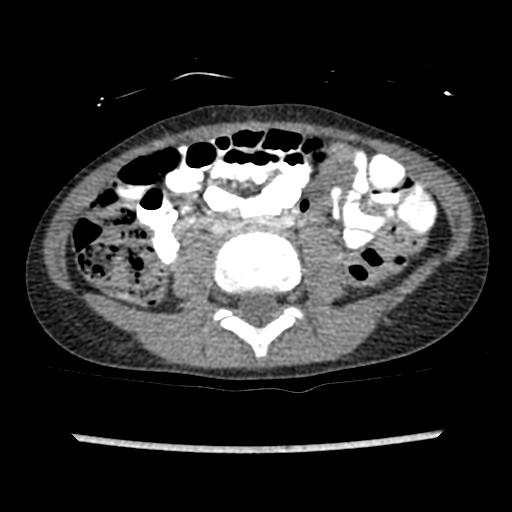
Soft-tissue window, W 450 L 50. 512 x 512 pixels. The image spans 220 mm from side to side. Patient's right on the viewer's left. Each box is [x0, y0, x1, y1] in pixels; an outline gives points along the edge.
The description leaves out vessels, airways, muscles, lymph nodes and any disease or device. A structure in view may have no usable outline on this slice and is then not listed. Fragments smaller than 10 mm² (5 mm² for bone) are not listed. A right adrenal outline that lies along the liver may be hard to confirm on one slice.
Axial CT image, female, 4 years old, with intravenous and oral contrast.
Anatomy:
Large intestine at outline 111,178 117,178 113,184 116,195 134,205 138,216 154,230 153,245 164,263 171,267 169,292 164,303 144,306 103,295 83,278 76,266 70,245 72,226 92,196; outline 337,141 346,141 352,146 356,155 356,167 349,174 339,177 335,182 330,194 330,209 327,219 319,225 306,225 298,218 296,205 302,197 310,177 310,155 320,147; [344, 240, 406, 288]. Small intestine: outline 264,126 314,131 324,137 323,144 306,158 309,173 300,186 295,203 276,214 249,215 232,207 224,211 201,209 183,215 175,226 178,241 175,257 166,261 156,246 156,230 141,216 134,202 118,193 122,168 136,155 154,146 233,128; outline 357,143 371,146 399,161 433,195 435,221 427,238 416,247 379,235 352,247 332,220 334,188 353,173 357,165 354,147. The bones are at outline 256,233 273,235 285,240 295,251 300,277 290,289 281,291 257,286 251,289 227,291 216,281 214,272 218,251 226,242 234,238; outline 289,307 297,309 301,313 301,317 296,317 294,322 289,327 282,330 267,345 265,355 259,357 256,355 254,349 249,343 232,330 223,327 220,324 220,319 214,319 214,315 217,311 225,309 230,311 233,316 236,316 254,328 262,329 277,319 284,312 284,310. Skin surface at outline 277,103 318,106 350,116 422,146 462,175 483,211 489,244 483,287 462,321 431,345 398,359 325,375 274,381 235,382 113,369 86,361 53,340 31,307 25,271 36,227 58,192 97,157 163,119 209,105.